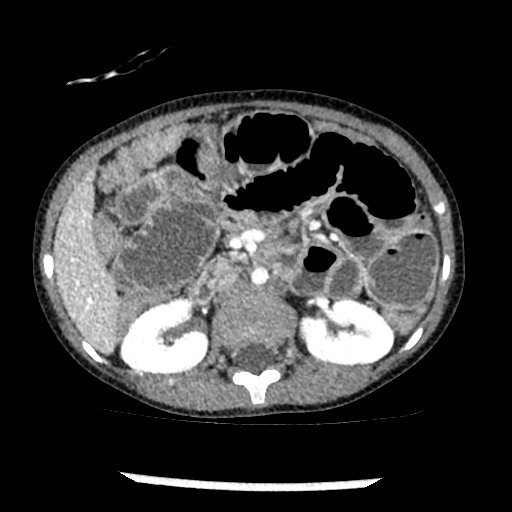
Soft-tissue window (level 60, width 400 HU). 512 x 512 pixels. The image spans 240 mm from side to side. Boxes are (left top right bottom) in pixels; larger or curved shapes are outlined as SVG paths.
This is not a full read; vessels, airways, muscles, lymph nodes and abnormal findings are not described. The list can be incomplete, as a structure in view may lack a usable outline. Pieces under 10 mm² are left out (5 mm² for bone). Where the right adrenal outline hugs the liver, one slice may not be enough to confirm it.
Pediatric CT, axial slice, girl, 5 years old, contrast-enhanced.
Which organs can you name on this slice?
Liver, large bowel, small bowel, right kidney, duodenum, pancreas, vertebral canal and left kidney.
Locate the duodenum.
Outline M215 257H223L227 259L229 265L227 268L223 269L218 274L215 284V290L211 299L206 304L200 305L191 298L190 294L204 266Z; (259 244 302 279).
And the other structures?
Liver: outline M95 164L92 239L117 295L114 344L107 354L97 350L70 317L60 293L54 262V241L62 210L78 183Z
Large bowel: (94 212 122 264); outline M178 124L215 125L202 134L189 133L184 135L173 150L157 162L156 168L145 169L135 179L108 192L100 190L98 168L108 161L117 150L139 136Z; outline M130 293H167L171 297L142 310L132 320L120 340L116 343L118 301L120 296Z; outline M314 121H325L337 124L367 136L374 140L375 143L370 141L354 139L341 131L334 129L327 128L318 131L314 128Z; outline M433 287V296L427 310L421 319L409 333L405 335L398 334L383 317L380 311L381 309L383 308L395 312H406L412 310L426 300Z
Small bowel: outline M256 110L297 114L317 133L335 132L373 145L401 163L429 217L438 247L435 279L418 305L409 309H393L375 300L364 288L350 299L293 292L289 286L290 279L310 242H327L347 254L349 252L343 240L328 229L310 207L269 225L223 229L198 272L178 287L140 291L123 290L117 286L111 274L112 262L139 227L124 225L116 219L113 202L117 193L166 165L187 136L206 135L230 120Z
Right kidney: outline M177 298L189 300L192 304V313L187 319L160 329L156 341L162 346H170L187 331L202 332L206 335L208 343L201 360L189 369L170 373L147 372L129 366L120 354V346L130 326L147 310Z
Pancreas: (224 251 248 261)
Vertebral canal: (236 340 272 370)
Left kidney: outline M338 301L363 304L385 321L391 330L393 340L383 356L370 362L343 364L316 358L308 351L300 335V321L303 317L323 319L331 335L339 330L354 333L357 331L353 325H341L334 318L332 306Z
Bone: (43 255 54 277); (82 341 102 361); outline M268 369L277 370L280 376L276 381L270 383L267 386L263 402L253 403L247 388L241 384L234 383L233 376L235 373L240 371H246L258 376Z; (404 328 422 349); (434 202 444 213); (442 255 450 279)
Body surface (skin): outline M254 89H286L332 96L371 110L409 133L440 168L457 203L463 231V287L448 325L429 351L400 375L355 401L324 411L263 417L210 419L177 415L146 405L103 382L82 367L56 337L38 300L33 278L32 244L36 215L56 171L76 149L100 132L148 108L177 98Z